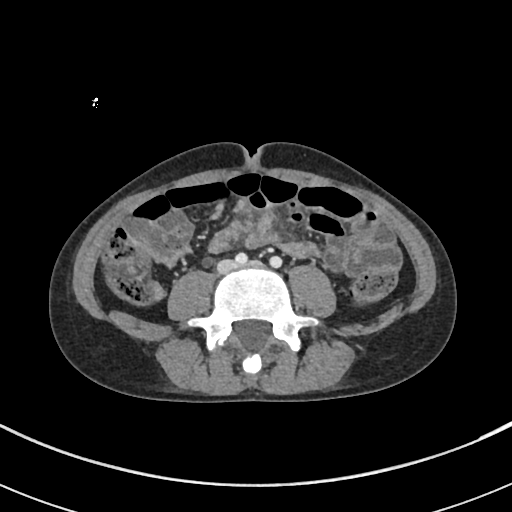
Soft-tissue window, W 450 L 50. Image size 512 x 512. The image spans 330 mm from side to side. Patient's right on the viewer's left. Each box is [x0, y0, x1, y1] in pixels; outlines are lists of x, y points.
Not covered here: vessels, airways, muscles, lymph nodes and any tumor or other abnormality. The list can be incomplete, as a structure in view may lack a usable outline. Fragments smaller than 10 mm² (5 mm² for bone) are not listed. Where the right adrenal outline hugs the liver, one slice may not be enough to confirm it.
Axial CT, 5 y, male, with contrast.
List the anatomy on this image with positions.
Small bowel: outline 249,171 302,185 331,185 353,194 381,214 391,227 403,255 400,268 375,265 355,277 349,277 332,270 319,257 295,257 273,244 254,249 238,247 212,254 207,250 208,244 215,233 231,223 238,201 236,195 224,202 216,219 209,218 215,211 214,204 191,205 183,210 194,225 194,234 189,242 192,251 180,256 172,268 156,262 142,245 131,238 121,223 139,204 168,188 224,180; outline 148,276 152,277 166,291 165,295 158,301 156,300 154,290 147,281; area 73.2 cm²
Large bowel: outline 118,226 121,226 129,238 147,252 151,260 151,269 145,277 145,281 152,290 155,300 148,305 135,305 120,298 106,283 102,265 103,250 111,231; [348, 267, 397, 304]; area 17.6 cm²
Bone: outline 252,269 266,270 279,276 287,290 292,311 297,316 317,321 312,326 306,325 297,330 297,350 293,350 286,341 275,337 273,324 266,319 245,317 233,321 229,335 222,344 216,342 212,349 207,345 206,330 200,325 188,323 192,319 206,318 212,314 216,289 224,277; [243, 354, 261, 373]
Body surface (skin): outline 218,142 230,142 249,149 273,142 289,142 324,152 391,194 433,231 451,264 457,304 451,333 429,364 404,381 360,395 314,401 197,403 147,399 114,391 85,376 66,358 52,330 48,296 54,265 68,238 100,204 153,166 186,150